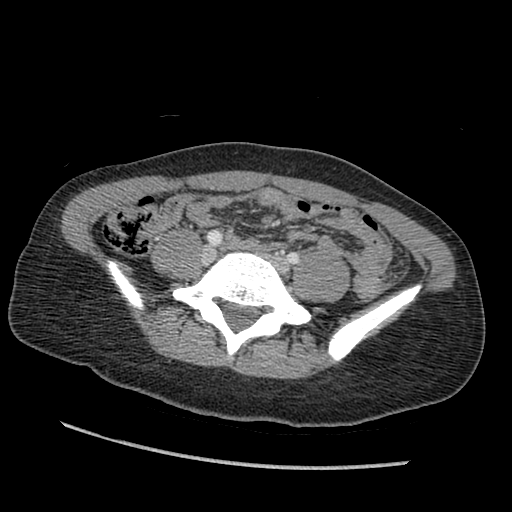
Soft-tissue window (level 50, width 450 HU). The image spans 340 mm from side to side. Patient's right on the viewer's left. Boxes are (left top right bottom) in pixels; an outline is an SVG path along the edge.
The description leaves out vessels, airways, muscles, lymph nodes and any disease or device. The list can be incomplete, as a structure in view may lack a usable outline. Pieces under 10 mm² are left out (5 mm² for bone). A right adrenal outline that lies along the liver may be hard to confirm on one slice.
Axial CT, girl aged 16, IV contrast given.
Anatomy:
Large intestine: outline M146 195H153L159 200V207L151 224V251L142 257L121 256L113 251L102 237V220L116 208Z; outline M287 230H296L313 233L319 236H327L346 254L377 273L382 280L381 289L376 294L368 298L358 295L354 289L352 281V275L356 269L349 261L333 249L308 240L298 239L289 243L284 239L283 236Z
Small intestine: outline M268 185L311 202L353 208L370 214L386 232L392 245V257L384 272L379 273L352 253L364 247L359 237L342 229L326 227L312 218L283 221L275 206L262 205L253 197L230 202L222 208H210L209 213L219 222L213 227H200L183 215L174 226L158 234L152 231L161 203L169 196L186 192L244 194Z
Skeleton: outline M110 262L116 264L120 272L134 288L135 291L139 294L142 304L140 308L129 301L116 283L108 266Z; outline M231 253H249L269 262L292 299L309 313L310 318L299 324L284 322L271 335L250 337L230 355L221 331L203 319L198 309L176 299L173 291L195 285L219 260Z with a hole M217 295L244 305L268 304L274 310L234 334L212 300Z; outline M418 285L420 287L417 293L409 302L381 321L376 327L368 331L343 357L337 360L332 357L329 353V343L333 336L342 327L403 291Z
Outer skin contour: outline M216 142L303 148L336 156L423 205L454 231L471 258L485 321L479 361L456 393L431 405L342 428L302 429L279 423L227 421L183 411L112 385L85 367L26 345L15 335L8 309L16 264L40 212L61 186L84 172L104 166Z